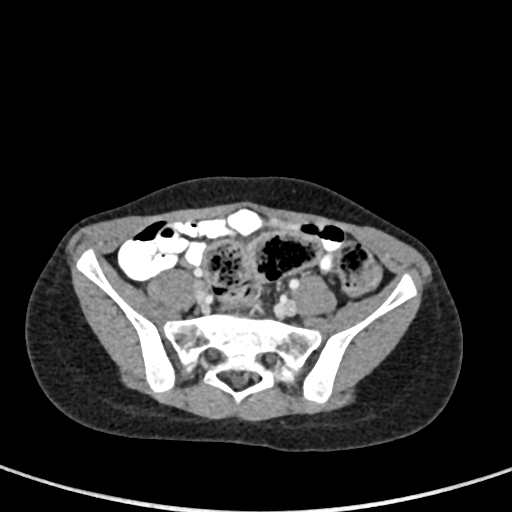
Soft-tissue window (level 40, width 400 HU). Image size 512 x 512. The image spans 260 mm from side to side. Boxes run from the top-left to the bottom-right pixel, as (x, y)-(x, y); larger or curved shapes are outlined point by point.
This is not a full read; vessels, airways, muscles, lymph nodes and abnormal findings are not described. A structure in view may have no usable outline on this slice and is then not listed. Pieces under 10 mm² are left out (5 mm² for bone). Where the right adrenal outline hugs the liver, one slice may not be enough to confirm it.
Axial CT, female, 6 years old, with contrast.
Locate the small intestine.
Outline (239, 208) (250, 208) (291, 221) (331, 223) (341, 227) (346, 237) (331, 257) (332, 271) (322, 274) (318, 269) (325, 247) (317, 236) (274, 227) (242, 239) (218, 237) (208, 241) (203, 247) (199, 266) (169, 267) (144, 281) (132, 279) (121, 271) (118, 265) (120, 247) (147, 224) (159, 219) (178, 222) (207, 220); 18.1 cm².
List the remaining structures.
Large intestine: outline (268, 229) (296, 231) (316, 237) (324, 249) (321, 259) (311, 267) (263, 285) (257, 291) (253, 304) (245, 309) (222, 305) (204, 277) (202, 257) (206, 245) (220, 238) (245, 240); (332, 240)-(383, 296); 21.6 cm²
Bones: outline (88, 250) (93, 252) (104, 277) (112, 289) (135, 312) (152, 323) (157, 330) (163, 350) (173, 370) (173, 384) (170, 388) (164, 391) (155, 391) (150, 386) (146, 377) (140, 339) (134, 325) (118, 303) (77, 267) (79, 259); outline (208, 315) (273, 320) (315, 331) (320, 341) (297, 369) (287, 365) (275, 351) (258, 352) (254, 361) (264, 370) (285, 367) (291, 378) (276, 380) (270, 387) (249, 393) (238, 401) (228, 391) (205, 381) (210, 368) (227, 361) (228, 357) (222, 350) (207, 347) (194, 361) (186, 364) (166, 336) (164, 327) (168, 322) with a hole (222, 369) (250, 369) (259, 373) (262, 380) (241, 392) (234, 392) (215, 376); outline (405, 274) (411, 278) (415, 287) (415, 294) (377, 316) (358, 331) (345, 347) (328, 397) (322, 402) (308, 399) (304, 395) (304, 381) (315, 366) (327, 341) (333, 335) (362, 322) (377, 310) (391, 295)
Skin surface: outline (211, 176) (280, 176) (318, 184) (399, 227) (429, 250) (449, 289) (462, 332) (462, 358) (457, 381) (447, 403) (431, 422) (406, 437) (371, 447) (292, 452) (235, 443) (113, 435) (74, 421) (48, 399) (30, 364) (25, 324) (34, 285) (59, 242) (74, 225) (89, 216) (171, 184)